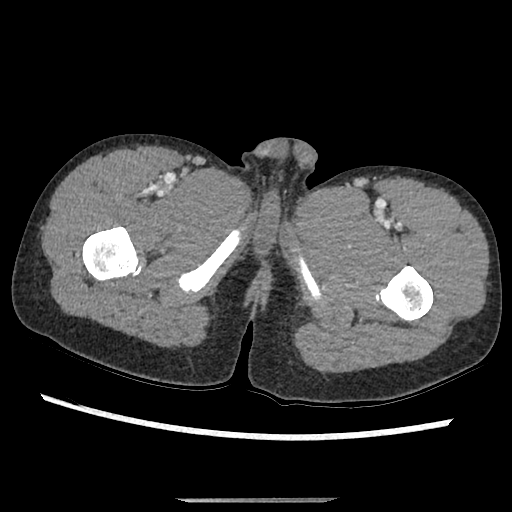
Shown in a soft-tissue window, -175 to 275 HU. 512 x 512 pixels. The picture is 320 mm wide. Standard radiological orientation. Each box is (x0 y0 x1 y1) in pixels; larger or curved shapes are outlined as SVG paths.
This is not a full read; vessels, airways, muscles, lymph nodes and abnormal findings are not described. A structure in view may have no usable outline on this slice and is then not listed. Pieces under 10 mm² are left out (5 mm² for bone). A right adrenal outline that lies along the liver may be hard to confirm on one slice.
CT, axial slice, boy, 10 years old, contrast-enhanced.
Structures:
The right proximal femur is at (82 226 141 280). Gonads (testes): (254 138 289 160); (292 139 317 169). Left proximal femur: (375 266 432 320). Other bones at outline M233 230L238 231L239 240L232 251L220 264L208 281L197 291H193L191 289L187 291L184 290L179 285L178 281L181 276L201 265Z; outline M300 259L303 260L319 290L320 294L317 298L312 295L304 279L301 272Z. Skin surface at outline M125 134H159L187 140L205 148L231 167H240L243 164L241 158L266 140L280 137L301 140L318 153L313 171L304 181L309 189L337 174L366 166H403L448 178L470 194L481 207L497 245L501 315L490 349L469 369L409 395L384 401L313 403L281 399L252 383L249 378V353L253 344L251 321L240 339L232 374L215 385H171L135 377L90 361L33 332L18 317L12 299L14 264L32 210L50 180L70 159L100 140Z.